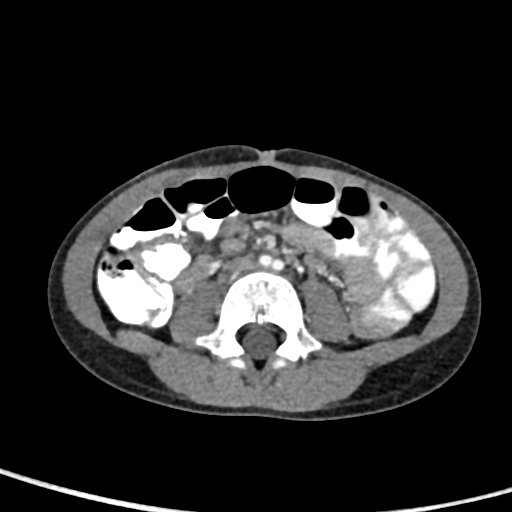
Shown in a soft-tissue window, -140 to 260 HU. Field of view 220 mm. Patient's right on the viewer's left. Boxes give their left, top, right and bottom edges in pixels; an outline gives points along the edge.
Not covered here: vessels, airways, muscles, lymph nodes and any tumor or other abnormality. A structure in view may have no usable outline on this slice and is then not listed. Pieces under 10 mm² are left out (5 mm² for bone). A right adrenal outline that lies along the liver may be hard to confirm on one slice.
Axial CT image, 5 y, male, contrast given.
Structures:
Large intestine: outline (161, 242) (180, 244) (191, 255) (188, 266) (172, 282) (173, 309) (170, 318) (164, 325) (153, 328) (117, 320) (96, 285) (103, 250) (111, 247) (127, 253); left=350, top=315, right=387, bottom=338
Small intestine: outline (258, 163) (350, 182) (382, 196) (403, 217) (429, 253) (435, 275) (432, 301) (395, 332) (373, 325) (356, 311) (350, 292) (336, 271) (316, 253) (285, 240) (278, 224) (268, 218) (251, 220) (245, 253) (214, 259) (206, 276) (195, 282) (191, 293) (183, 296) (176, 294) (173, 284) (194, 259) (193, 252) (184, 244) (161, 240) (128, 251) (110, 244) (111, 233) (158, 188) (181, 178) (224, 175)
Bones: outline (260, 273) (279, 276) (290, 284) (301, 308) (303, 326) (320, 344) (318, 349) (309, 351) (305, 357) (300, 355) (295, 360) (282, 357) (276, 351) (285, 341) (286, 331) (276, 323) (259, 323) (257, 320) (244, 323) (236, 330) (235, 340) (243, 350) (238, 356) (223, 358) (208, 347) (196, 343) (197, 338) (208, 336) (218, 328) (221, 307) (232, 285) (245, 276); left=231, top=359, right=243, bottom=367; left=274, top=359, right=284, bottom=367
Skin surface: outline (223, 145) (261, 150) (296, 149) (335, 158) (410, 192) (453, 228) (467, 248) (477, 272) (480, 317) (469, 353) (443, 384) (405, 405) (342, 419) (304, 421) (212, 415) (175, 409) (130, 395) (96, 377) (72, 356) (56, 332) (47, 297) (52, 262) (68, 232) (96, 202) (134, 176) (184, 154)